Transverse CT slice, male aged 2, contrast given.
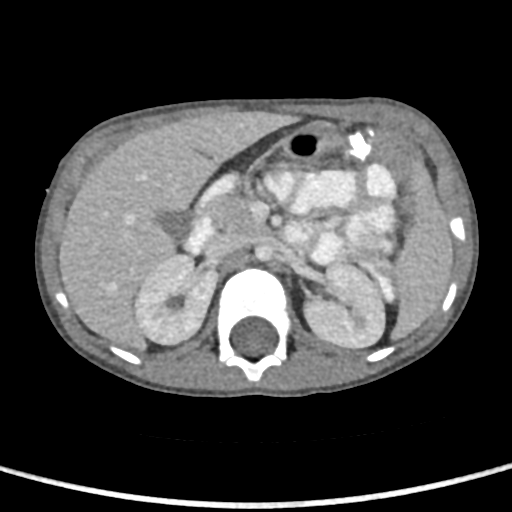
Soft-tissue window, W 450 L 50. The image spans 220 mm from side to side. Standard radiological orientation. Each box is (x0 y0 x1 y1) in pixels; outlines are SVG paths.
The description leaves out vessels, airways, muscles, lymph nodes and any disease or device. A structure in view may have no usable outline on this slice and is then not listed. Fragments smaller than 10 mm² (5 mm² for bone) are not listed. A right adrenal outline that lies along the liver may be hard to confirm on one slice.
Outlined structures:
| Organ or tissue | Where |
|---|---|
| Liver | outline M234 111L267 112L298 119L260 137L221 163L187 207H160L152 211L154 224L169 237L176 250L148 270L133 300V318L145 338L146 348L124 345L90 329L80 319L68 297L59 263L68 213L80 186L107 155L140 134L182 120Z; area 41.4 cm² |
| Right kidney | outline M179 254L192 259L194 276L212 270L217 274V279L203 319L195 332L178 343L164 344L151 339L141 330L135 316V303L151 270L164 260Z; area 9.6 cm² |
| Gallbladder | outline M184 209L191 210L193 215L190 219V231L188 236L183 242L178 243L169 234L159 227L156 223L154 212L156 210Z; area 1.8 cm² |
| Duodenum | outline M230 172H236L239 176V180L232 189L213 197L206 203L204 213L209 216L215 233L205 243L200 255L196 256L184 247V243L191 233V222L194 217V204L201 193L210 184Z; area 3.0 cm² |
| Pancreas | outline M221 196H236L244 198L248 203L252 219L259 225L269 227L272 230L273 235L267 237H219L212 217L206 211V207L209 202Z; area 3.4 cm² |
| Vertebral canal | outline M248 316H257L266 321L271 327L274 335L272 344L265 351L253 355L244 353L238 349L233 339L236 325L242 319Z |
| Small bowel | outline M374 163L388 169L395 186L393 202L398 220L394 256L398 302L395 305L384 300L373 275L357 263L335 258L319 265L299 247L283 242L278 235V228L293 220L321 221L332 214L347 216L345 209L326 205L315 207L301 217L289 213L269 194L261 178V171L269 168L358 171Z; area 20.8 cm² |
| Stomach | outline M311 125H324L335 128L342 135L345 141L344 147L316 161H303L290 157L283 148L284 143L302 129Z; area 3.1 cm² |
| Left kidney | outline M334 261L355 266L374 284L381 297L385 316L384 328L380 337L365 347H345L320 338L304 316V300L309 293L321 296L325 301L339 304L342 302L331 290L326 274L328 266Z; area 9.0 cm² |
| Large bowel | outline M368 125L394 130L418 144L411 158L412 213L405 236L396 206L398 189L390 169L380 162L368 163L362 168H353L343 163L339 157L348 145L346 136Z; area 6.6 cm² |
| Spleen | outline M418 150L446 219L452 266L447 285L433 310L411 332L392 341L390 334L400 308L397 261L413 220V162Z; area 11.5 cm² |
| Bone | (111 347 139 363); outline M247 269L265 271L279 282L285 296L284 309L289 320L285 335V358L279 365L268 366L257 380H250L239 366L227 365L220 360L218 316L222 291L233 276Z with a hole M247 315L266 318L280 335L274 353L256 364L235 356L228 341L231 327Z; (367 347 393 361); (443 284 456 310); (450 218 464 239) |
| Body surface (skin) | outline M350 97L388 98L423 113L446 137L465 174L477 217V267L461 314L434 348L388 375L348 389L293 397H202L157 391L129 382L90 362L64 340L46 312L37 284L36 227L44 196L58 164L86 132L127 112L186 101Z |